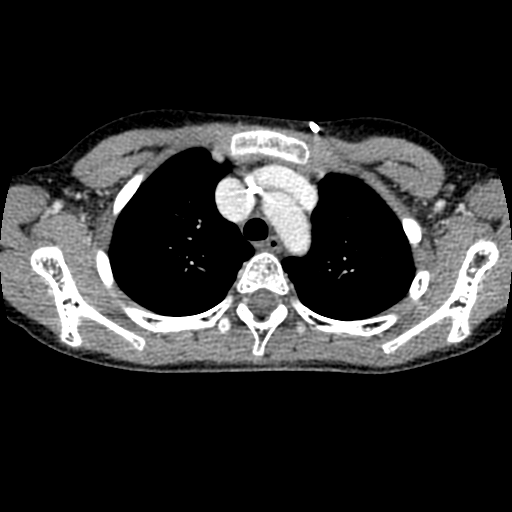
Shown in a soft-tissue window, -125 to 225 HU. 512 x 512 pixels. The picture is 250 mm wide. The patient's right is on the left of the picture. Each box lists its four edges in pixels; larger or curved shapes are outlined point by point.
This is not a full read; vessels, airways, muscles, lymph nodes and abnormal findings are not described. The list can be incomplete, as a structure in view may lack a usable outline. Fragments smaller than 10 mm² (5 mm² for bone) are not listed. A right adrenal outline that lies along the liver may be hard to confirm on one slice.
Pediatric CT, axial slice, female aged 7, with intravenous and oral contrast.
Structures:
[{"structure": "right lung", "location": ["outline (195, 147) (207, 150) (215, 161) (228, 165) (228, 172) (215, 187) (215, 204) (224, 218) (239, 226) (239, 236) (254, 248) (254, 252) (242, 264) (226, 295) (217, 304) (191, 315) (163, 315) (140, 305) (121, 290) (112, 273) (108, 250) (114, 224) (140, 185) (167, 159)"], "area": "39.2 cm²"},
{"structure": "spinal canal", "location": ["left=248, top=289, right=276, bottom=315"]},
{"structure": "esophagus", "location": ["left=251, top=236, right=280, bottom=250"]},
{"structure": "left lung", "location": ["outline (328, 174) (355, 178) (370, 188) (396, 217) (409, 245) (414, 273) (407, 291) (392, 305) (368, 317) (336, 319) (314, 311) (300, 300) (282, 266) (285, 258) (300, 258) (310, 250) (311, 216) (319, 200) (319, 183)"], "area": "30.7 cm²"},
{"structure": "bones", "location": ["outline (43, 247) (56, 247) (61, 252) (81, 298) (106, 319) (142, 338) (144, 344) (141, 349) (103, 323) (81, 314) (77, 316) (78, 323) (76, 326) (81, 340) (79, 344) (71, 345) (62, 339) (61, 318) (54, 295) (49, 291) (52, 288) (31, 264) (33, 253)", "left=97, top=251, right=111, bottom=286", "outline (137, 176) (141, 177) (141, 180) (137, 188) (122, 207) (115, 212) (114, 203) (118, 194) (133, 178)", "outline (228, 296) (231, 297) (231, 302) (221, 315) (223, 317) (227, 317) (231, 324) (224, 333) (221, 333) (218, 329) (222, 319) (221, 316) (214, 322) (213, 325) (208, 327) (162, 332) (149, 330) (141, 326) (133, 320) (126, 311) (127, 309) (137, 308) (159, 316) (193, 316) (213, 308)", "left=231, top=130, right=309, bottom=163", "outline (241, 303) (247, 307) (252, 314) (252, 319) (257, 323) (266, 322) (270, 318) (272, 312) (280, 304) (283, 305) (287, 311) (284, 318) (270, 334) (264, 344) (265, 350) (261, 354) (257, 355) (253, 352) (256, 339) (248, 325) (237, 312) (237, 308)", "left=238, top=253, right=287, bottom=294", "outline (296, 301) (318, 315) (344, 322) (368, 320) (388, 315) (393, 316) (395, 319) (385, 329) (367, 336) (350, 334) (346, 331) (317, 331) (298, 312) (294, 305) (294, 302)", "left=295, top=322, right=305, bottom=333", "outline (482, 240) (492, 242) (498, 256) (494, 264) (483, 272) (477, 284) (476, 297) (468, 313) (468, 333) (466, 336) (456, 342) (448, 340) (455, 318) (446, 315) (401, 343) (394, 355) (385, 352) (382, 347) (384, 344) (421, 323) (445, 303) (454, 290) (468, 250)", "left=402, top=219, right=421, bottom=242", "left=410, top=272, right=428, bottom=300"]},
{"structure": "skin surface", "location": ["outline (159, 108) (305, 120) (361, 116) (388, 118) (421, 130) (462, 158) (487, 166) (498, 178) (510, 208) (510, 302) (498, 330) (484, 344) (467, 353) (386, 374) (138, 372) (76, 359) (39, 342) (11, 319) (1, 302) (1, 208) (12, 183) (23, 172) (59, 157) (98, 127) (128, 114)"]}]